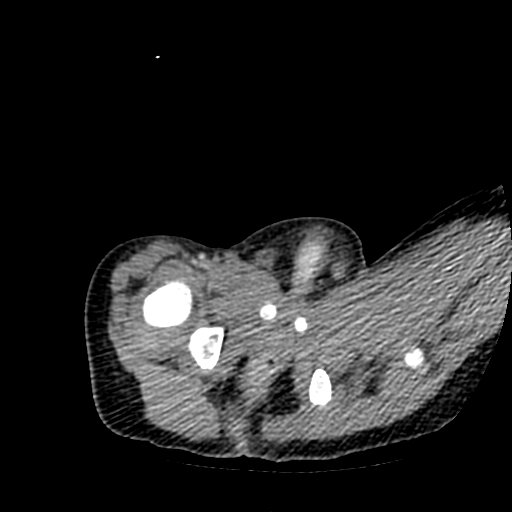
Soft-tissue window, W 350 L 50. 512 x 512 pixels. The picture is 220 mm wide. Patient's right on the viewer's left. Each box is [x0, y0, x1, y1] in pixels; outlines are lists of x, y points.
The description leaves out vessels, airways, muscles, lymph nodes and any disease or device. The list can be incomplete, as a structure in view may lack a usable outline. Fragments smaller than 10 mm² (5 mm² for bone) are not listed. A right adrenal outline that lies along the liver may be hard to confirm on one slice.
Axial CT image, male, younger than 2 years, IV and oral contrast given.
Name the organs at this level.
Right proximal femur, rectum, prostate and left proximal femur.
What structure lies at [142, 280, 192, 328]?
Right proximal femur.
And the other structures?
- Rectum: [239, 350, 284, 407]; about 3.2 cm² on this slice
- Prostate: [264, 330, 289, 349]
- Left proximal femur: [403, 346, 427, 372]; about 1.0 cm² on this slice
- Other bones: [189, 327, 223, 369]; [261, 304, 275, 319]; [295, 318, 306, 330]; [309, 369, 331, 405]
- Outer skin contour: outline 488,188 497,190 501,195 511,242 505,309 493,345 481,362 470,393 457,412 437,429 410,439 355,448 336,457 275,461 247,455 214,457 171,445 157,445 122,435 102,418 96,402 85,310 92,277 115,247 126,244 146,248 161,238 182,238 209,248 227,249 273,224 311,217 334,220 349,228 359,240 364,260 371,264 400,247 412,232 445,208 469,194